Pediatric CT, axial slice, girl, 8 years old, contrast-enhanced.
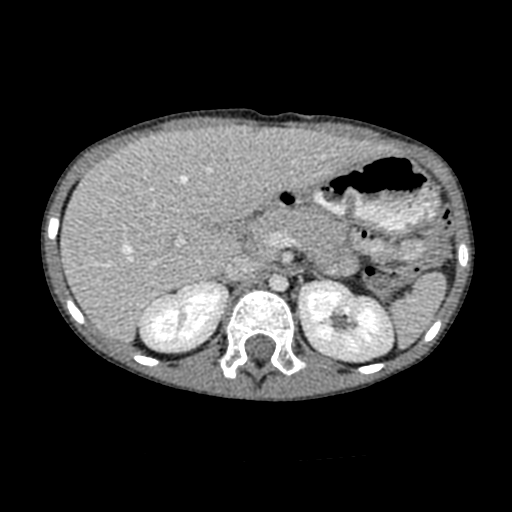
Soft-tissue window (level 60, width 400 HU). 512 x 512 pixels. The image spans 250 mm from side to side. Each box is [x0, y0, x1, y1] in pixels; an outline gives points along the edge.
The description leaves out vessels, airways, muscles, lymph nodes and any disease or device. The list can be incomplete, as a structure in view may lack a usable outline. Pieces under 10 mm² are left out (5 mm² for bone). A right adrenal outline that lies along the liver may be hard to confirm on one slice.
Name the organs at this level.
Liver, right kidney, vertebral canal, pancreas, stomach, left adrenal, left kidney, small bowel, large bowel and spleen.
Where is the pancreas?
Outline 296,207 317,208 339,219 347,233 347,246 338,253 322,259 311,254 293,235 274,229 268,232 264,239 278,251 277,258 273,261 263,261 252,254 248,248 247,237 253,222 268,210.
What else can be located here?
Liver: outline 221,126 302,129 370,140 394,150 358,161 301,189 278,190 235,217 217,223 241,251 226,263 220,277 188,281 163,291 141,312 131,340 122,342 109,336 86,314 63,268 61,232 72,196 90,168 143,136 162,131
Right kidney: outline 203,281 220,283 228,293 223,313 211,334 200,344 177,352 158,351 147,345 139,330 139,321 146,309 162,295
Vertebral canal: [245, 334, 275, 360]
Stomach: outline 387,154 403,154 411,158 438,184 441,211 431,224 404,235 388,235 355,221 350,214 342,218 314,203 273,203 281,192 305,190 352,166
Left adrenal: outline 292,261 310,267 322,277 318,277 308,271 302,271 302,282 298,286 297,273
Left kidney: outline 315,280 339,282 354,294 375,300 390,320 394,334 391,348 380,356 364,361 342,360 316,349 306,336 298,307 301,286
Small bowel: outline 349,223 391,239 409,238 431,227 435,227 435,231 423,251 412,259 388,261 360,254 357,268 352,274 331,276 319,272 317,265 320,262 327,262 349,249
Large bowel: outline 446,203 450,206 454,221 454,240 448,259 442,265 422,271 406,286 386,300 383,300 365,284 360,270 361,266 366,263 379,265 406,264 422,257 431,248 440,233 440,221
Spleen: outline 432,272 439,272 445,278 446,289 443,299 425,329 410,345 401,350 398,346 396,327 390,314 390,307 394,301 410,293 420,276
Bone: [48, 218, 58, 238]; [67, 301, 83, 322]; [134, 355, 157, 366]; outline 260,290 276,295 288,307 293,322 290,349 304,365 288,375 281,371 271,362 276,346 275,341 269,335 258,332 245,340 244,349 247,358 235,368 235,377 227,377 221,367 221,360 228,350 227,327 234,308 246,294; [359, 364, 382, 374]; [425, 321, 440, 341]; [458, 244, 467, 265]
Body surface (skin): outline 214,108 324,114 361,120 413,138 445,160 465,196 473,232 474,260 463,303 443,338 427,356 395,375 348,393 299,401 252,401 204,395 155,383 104,359 75,334 52,298 41,257 42,219 59,177 81,151 114,132 159,116